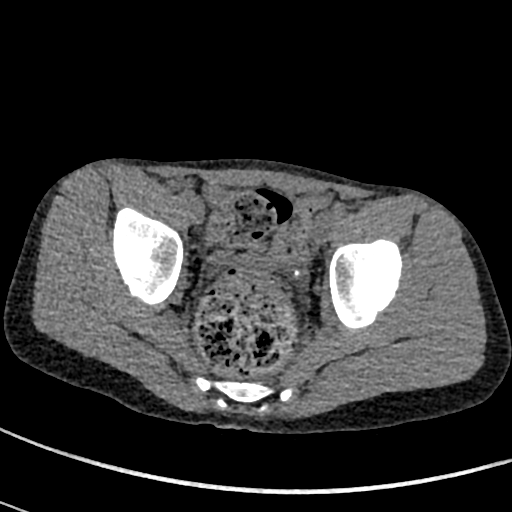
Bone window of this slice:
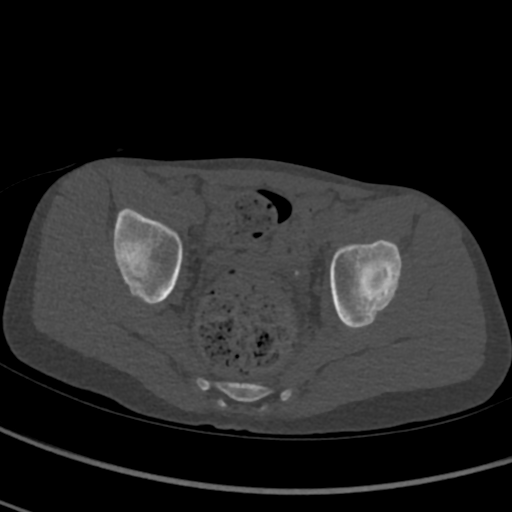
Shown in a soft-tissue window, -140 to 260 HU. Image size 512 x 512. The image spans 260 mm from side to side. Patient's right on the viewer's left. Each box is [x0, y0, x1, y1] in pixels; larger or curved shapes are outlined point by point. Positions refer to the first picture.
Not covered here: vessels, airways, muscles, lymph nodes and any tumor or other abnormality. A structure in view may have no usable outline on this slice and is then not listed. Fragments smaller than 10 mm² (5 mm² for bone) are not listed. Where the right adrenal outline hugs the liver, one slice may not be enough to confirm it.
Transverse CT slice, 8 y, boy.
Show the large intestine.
Outline 204,183 234,189 263,186 293,195 331,190 335,194 311,220 306,265 281,272 257,264 235,263 206,278 203,260 209,247 203,241 203,233 209,211 201,190.
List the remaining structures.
- Rectum: outline 236,265 256,266 275,272 287,283 296,303 300,330 295,352 280,372 267,379 248,381 219,376 205,367 194,345 192,322 202,296 218,275
- Skeleton: outline 124,208 130,208 161,222 173,230 181,241 182,261 176,283 167,297 160,302 149,304 132,295 116,263 113,232 117,215; [196, 378, 210, 390]; [215, 382, 271, 401]; [218, 400, 225, 406]; [281, 389, 291, 400]; outline 379,239 390,241 398,248 401,258 398,285 394,296 377,312 371,323 351,328 338,317 332,301 330,264 340,247 371,243
- Outer skin contour: outline 109,158 271,160 363,182 408,188 429,196 462,222 481,251 510,323 510,373 485,400 450,415 379,429 281,435 151,417 34,369 13,352 1,333 1,305 28,226 40,200 55,182 80,166